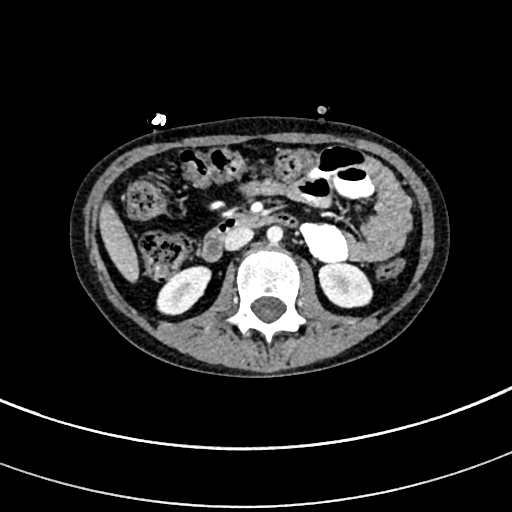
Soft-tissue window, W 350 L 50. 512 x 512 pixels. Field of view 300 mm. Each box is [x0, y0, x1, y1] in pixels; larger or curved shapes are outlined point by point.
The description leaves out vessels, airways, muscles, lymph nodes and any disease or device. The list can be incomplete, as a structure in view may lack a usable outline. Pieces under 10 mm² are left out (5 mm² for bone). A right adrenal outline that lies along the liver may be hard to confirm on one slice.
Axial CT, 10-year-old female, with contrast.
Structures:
The spinal canal is at outline 263,298 273,298 278,300 282,304 283,311 277,318 273,320 264,320 254,312 254,303 257,300. Liver: outline 105,200 110,203 117,214 135,250 138,262 138,278 134,282 129,281 118,269 102,238 99,227 99,218 102,203. Pancreas: [235, 212, 257, 221]. The duodenum is at outline 277,213 286,213 293,216 298,222 297,225 295,227 288,227 279,222 271,222 257,228 246,226 234,227 230,229 223,237 221,256 219,259 213,262 209,262 201,256 204,236 224,219 231,217 237,218 247,223 256,223 267,216. Small intestine: [208, 200, 224, 211]; outline 333,145 351,146 379,160 392,170 410,197 412,230 402,250 393,257 371,263 347,260 322,262 310,253 299,229 304,222 325,221 346,228 359,237 358,225 370,213 376,198 374,193 360,199 347,199 334,191 330,207 314,208 285,195 246,198 237,190 242,182 264,178 274,178 289,185 316,165 322,149. The large intestine is at outline 134,180 146,181 157,186 166,197 166,209 150,219 129,219 126,212 127,186 131,181; outline 149,230 161,230 167,234 183,232 192,244 192,250 182,260 180,268 163,282 156,281 146,273 143,256 138,247 140,236 142,233; outline 212,147 227,148 232,152 237,150 249,166 255,162 271,166 278,151 285,148 312,150 317,154 317,159 303,175 288,183 272,175 259,174 254,178 249,172 244,173 239,181 234,179 222,184 213,181 207,188 202,188 194,181 185,180 180,168 179,152 189,148 206,153; outline 399,257 405,260 405,265 401,272 385,280 379,280 376,278 375,272 379,266 387,264. The right kidney is at outline 194,266 205,266 211,271 209,281 200,297 180,314 174,315 159,311 156,304 158,294 162,287 179,272. The left kidney is at outline 331,263 351,264 364,273 372,289 372,297 367,304 345,308 336,305 328,298 322,289 318,273 321,267. Bones: outline 259,251 285,254 294,263 299,276 294,309 304,319 295,331 275,331 269,341 261,331 250,327 242,332 238,324 230,320 240,307 237,281 239,268 248,256 with a hole 262,295 278,297 287,306 286,311 270,324 258,319 249,306 253,300. Skin surface: outline 242,116 298,116 359,126 403,147 435,179 449,219 449,251 445,267 435,290 417,316 380,349 335,367 297,375 228,377 201,373 157,359 133,345 102,314 82,286 72,261 68,229 74,198 86,175 119,146 154,130.